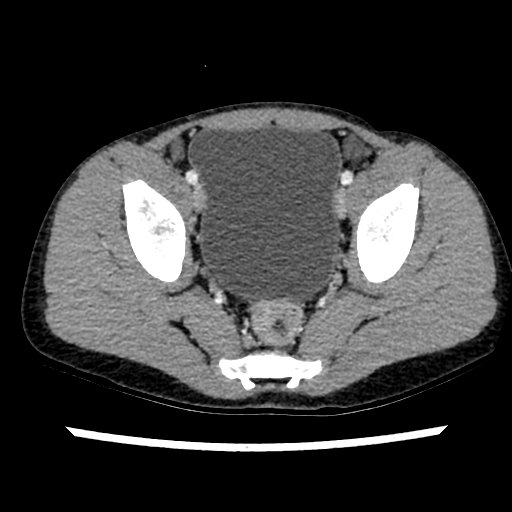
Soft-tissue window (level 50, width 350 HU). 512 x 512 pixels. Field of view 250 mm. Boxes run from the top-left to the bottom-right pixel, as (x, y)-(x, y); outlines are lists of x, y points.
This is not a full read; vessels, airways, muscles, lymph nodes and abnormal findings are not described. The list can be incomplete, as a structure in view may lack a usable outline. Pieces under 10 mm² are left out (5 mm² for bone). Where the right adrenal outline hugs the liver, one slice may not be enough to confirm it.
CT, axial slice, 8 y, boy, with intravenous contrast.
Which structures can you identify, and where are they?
Small bowel: (171, 139)-(185, 163). Bladder at outline (263, 128) (326, 133) (335, 139) (341, 153) (332, 200) (338, 222) (333, 269) (326, 284) (303, 301) (281, 297) (241, 299) (208, 274) (201, 252) (200, 233) (208, 196) (190, 162) (190, 143) (199, 131) (205, 129) (243, 131). Rectum at (249, 300)-(302, 346). Large bowel at (342, 133)-(372, 162). The bone is at outline (139, 179) (172, 204) (184, 223) (184, 257) (181, 271) (173, 281) (164, 281) (149, 273) (132, 249) (127, 232) (122, 187); (219, 354)-(321, 389); outline (403, 183) (410, 183) (419, 190) (410, 250) (391, 277) (381, 282) (372, 282) (364, 275) (357, 256) (358, 224) (362, 214) (373, 201). Body surface (skin) at outline (259, 101) (306, 102) (349, 112) (380, 128) (408, 133) (431, 143) (464, 170) (482, 195) (510, 250) (510, 300) (497, 337) (483, 357) (401, 395) (355, 407) (307, 411) (217, 409) (177, 403) (127, 389) (58, 363) (31, 344) (21, 315) (30, 255) (50, 203) (76, 166) (103, 145) (137, 130) (208, 108).